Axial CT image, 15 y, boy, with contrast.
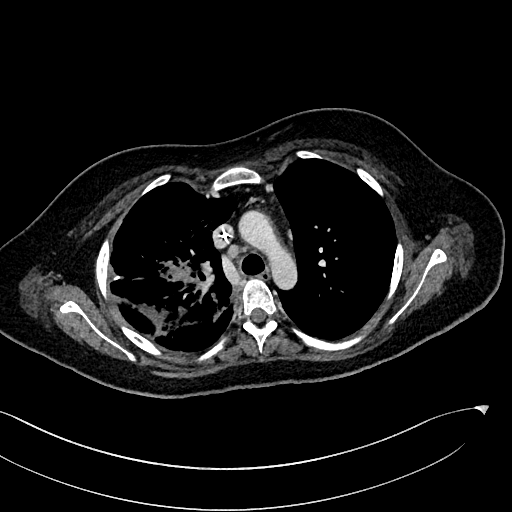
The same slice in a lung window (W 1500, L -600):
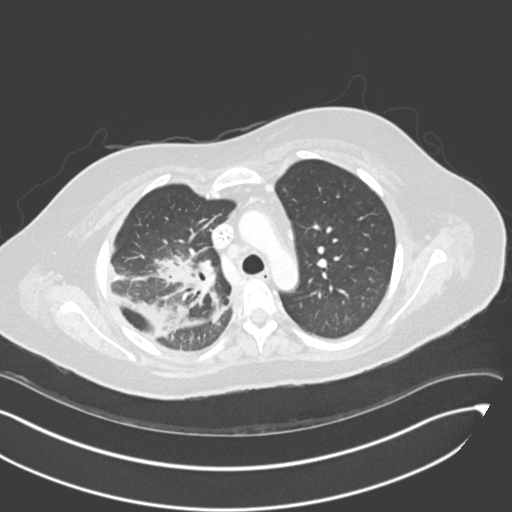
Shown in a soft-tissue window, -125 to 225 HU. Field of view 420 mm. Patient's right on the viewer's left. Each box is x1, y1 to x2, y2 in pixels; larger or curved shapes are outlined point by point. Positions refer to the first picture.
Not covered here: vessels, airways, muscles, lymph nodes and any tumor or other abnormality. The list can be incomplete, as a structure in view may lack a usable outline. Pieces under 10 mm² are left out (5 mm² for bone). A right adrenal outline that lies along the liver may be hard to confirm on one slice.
Outlined structures:
- Right lung: outline [169, 182, 188, 184, 208, 198, 230, 195, 238, 201, 231, 216, 211, 234, 220, 254, 223, 273, 231, 285, 233, 312, 219, 338, 209, 347, 195, 352, 173, 350, 158, 343, 156, 338, 162, 333, 161, 319, 149, 307, 142, 307, 140, 311, 153, 324, 153, 333, 134, 328, 122, 315, 122, 299, 112, 292, 110, 286, 120, 277, 110, 263, 110, 256, 114, 236, 123, 219, 143, 195] with a hole [178, 259, 187, 261, 195, 269, 206, 261, 210, 263, 214, 281, 206, 291, 186, 288, 180, 282, 169, 281, 163, 276, 163, 264]; 100.0 cm²
- Spinal canal: x1=250 y1=307 x2=266 y2=322
- Esophagus: x1=260 y1=272 x2=270 y2=281
- Left lung: outline [310, 158, 344, 168, 364, 182, 383, 201, 395, 231, 391, 276, 383, 298, 362, 325, 336, 339, 307, 333, 299, 327, 286, 312, 279, 295, 280, 291, 291, 291, 298, 283, 298, 261, 290, 220, 274, 184, 291, 164] with a hole [321, 258, 326, 261, 324, 268, 317, 264]; 105.9 cm²
- Bones: outline [68, 301, 74, 302, 85, 314, 89, 321, 103, 335, 130, 353, 133, 356, 133, 359, 130, 359, 124, 351, 120, 351, 120, 349, 117, 346, 99, 335, 80, 313, 76, 311, 69, 311, 65, 313, 60, 311, 60, 307]; x1=96 y1=242 x2=109 y2=295; outline [123, 327, 145, 338, 159, 353, 153, 354, 136, 345, 124, 333, 122, 329]; outline [166, 175, 169, 177, 164, 183, 156, 185, 144, 192, 145, 189, 155, 179]; outline [220, 343, 221, 347, 216, 352, 208, 357, 201, 359, 202, 356]; x1=214 y1=168 x2=259 y2=189; x1=243 y1=280 x2=275 y2=314; outline [271, 320, 273, 320, 277, 325, 266, 336, 262, 343, 262, 348, 260, 351, 257, 340, 243, 327, 243, 325, 249, 321, 257, 329, 260, 330, 264, 328, 266, 324]; outline [295, 330, 311, 338, 330, 344, 341, 344, 356, 338, 359, 339, 344, 348, 331, 350, 322, 349, 308, 344, 296, 333]; x1=298 y1=152 x2=318 y2=157; outline [359, 169, 364, 171, 374, 179, 380, 187, 381, 193, 379, 193, 358, 174]; outline [399, 245, 403, 252, 401, 273, 397, 285, 390, 295, 394, 260]; outline [436, 249, 440, 249, 445, 254, 446, 259, 444, 261, 434, 264, 427, 271, 423, 278, 423, 283, 419, 287, 415, 295, 404, 309, 391, 322, 391, 319, 408, 302, 418, 288, 424, 276, 424, 272, 430, 258]
- Skin surface: outline [318, 108, 349, 108, 382, 118, 398, 128, 437, 164, 476, 187, 489, 199, 501, 219, 505, 247, 499, 285, 481, 309, 398, 357, 344, 377, 173, 399, 138, 395, 103, 385, 1, 335, 1, 244, 24, 229, 86, 168, 107, 156, 139, 146, 210, 144, 231, 140, 281, 118]